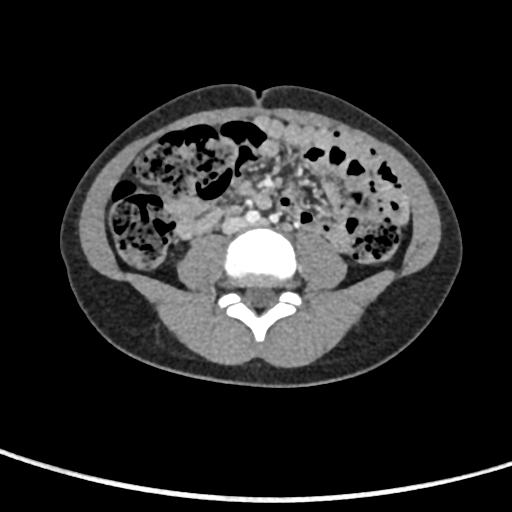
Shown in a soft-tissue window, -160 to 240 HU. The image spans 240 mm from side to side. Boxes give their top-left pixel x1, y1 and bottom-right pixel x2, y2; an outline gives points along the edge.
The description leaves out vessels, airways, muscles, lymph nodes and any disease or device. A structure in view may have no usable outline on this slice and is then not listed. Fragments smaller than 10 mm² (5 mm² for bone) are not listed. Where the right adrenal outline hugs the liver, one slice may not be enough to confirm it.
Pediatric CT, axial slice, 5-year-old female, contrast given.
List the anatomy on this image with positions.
Large intestine: outline [201, 123, 213, 124, 224, 137, 235, 143, 236, 152, 229, 164, 211, 181, 204, 184, 197, 180, 187, 195, 169, 199, 163, 204, 164, 210, 176, 221, 176, 232, 165, 259, 157, 269, 135, 269, 123, 261, 114, 247, 108, 224, 110, 194, 136, 157, 153, 140, 171, 130]; x1=349 y1=216 x2=402 y2=265
Small intestine: outline [258, 116, 334, 128, 377, 148, 405, 184, 410, 203, 408, 223, 389, 213, 367, 219, 350, 236, 344, 252, 322, 235, 301, 227, 292, 216, 276, 207, 279, 195, 276, 176, 289, 178, 295, 183, 302, 206, 313, 210, 319, 220, 330, 218, 332, 211, 324, 188, 301, 162, 298, 149, 282, 143, 279, 154, 245, 168, 245, 174, 257, 189, 269, 186, 274, 190, 270, 208, 258, 207, 249, 197, 230, 190, 221, 204, 241, 206, 242, 212, 224, 218, 210, 231, 189, 239, 180, 237, 180, 224, 168, 210, 167, 203, 187, 198, 197, 182, 204, 186, 211, 184, 231, 165, 239, 146, 235, 139, 220, 129, 223, 121]
Bones: outline [286, 292, 291, 292, 297, 295, 300, 299, 300, 303, 292, 305, 295, 308, 293, 313, 280, 317, 272, 323, 265, 331, 264, 337, 261, 341, 258, 341, 255, 338, 251, 328, 243, 321, 228, 315, 227, 309, 231, 305, 230, 304, 223, 307, 219, 304, 219, 301, 222, 297, 228, 294, 235, 294, 239, 297, 239, 302, 251, 311, 257, 318, 259, 318, 275, 306, 280, 301, 280, 296]; outline [265, 230, 271, 230, 288, 241, 294, 253, 294, 271, 284, 278, 265, 273, 247, 272, 240, 276, 228, 273, 225, 264, 230, 244, 248, 231]
Skin surface: outline [216, 84, 251, 88, 301, 86, 345, 100, 405, 140, 422, 157, 443, 187, 461, 235, 459, 270, 432, 320, 405, 349, 383, 365, 350, 379, 294, 388, 206, 381, 153, 367, 125, 354, 97, 331, 79, 306, 66, 274, 60, 231, 69, 200, 82, 176, 98, 155, 138, 119, 184, 93]